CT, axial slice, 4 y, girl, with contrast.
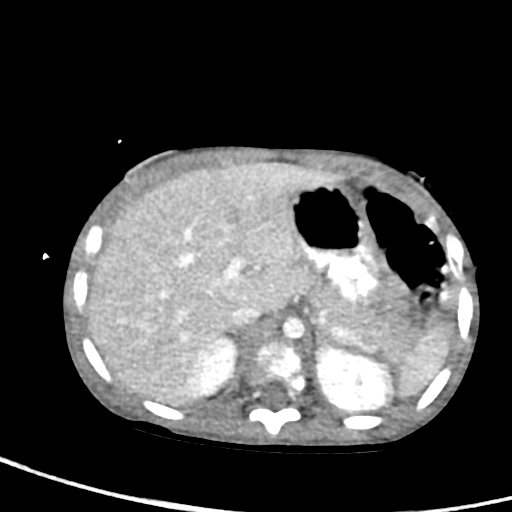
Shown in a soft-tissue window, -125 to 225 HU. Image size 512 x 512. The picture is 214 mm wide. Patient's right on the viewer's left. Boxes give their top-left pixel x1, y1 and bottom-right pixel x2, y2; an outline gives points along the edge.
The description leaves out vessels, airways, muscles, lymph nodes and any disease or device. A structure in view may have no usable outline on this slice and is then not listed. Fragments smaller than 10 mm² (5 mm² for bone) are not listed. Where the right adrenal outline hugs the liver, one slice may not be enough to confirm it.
Anatomy:
The liver is at outline [268, 162, 348, 177, 341, 181, 305, 182, 296, 186, 287, 197, 289, 230, 299, 258, 315, 283, 272, 313, 242, 326, 232, 325, 199, 349, 183, 386, 184, 393, 199, 401, 198, 404, 174, 407, 134, 391, 108, 367, 92, 338, 88, 323, 92, 277, 116, 220, 134, 201, 179, 174, 214, 166]. The right kidney is at x1=185 y1=337 x2=237 y2=399. Right adrenal gland: x1=225 y1=329 x2=238 y2=341. Spinal canal: x1=260 y1=381 x2=288 y2=410. The stomach is at outline [313, 183, 340, 186, 353, 198, 363, 216, 384, 283, 381, 300, 370, 309, 362, 311, 351, 305, 317, 277, 302, 259, 290, 223, 289, 202, 298, 188]. Pancreas at outline [319, 283, 322, 283, 352, 309, 389, 324, 420, 332, 419, 337, 393, 367, 378, 355, 364, 351, 353, 332, 332, 325, 316, 314, 312, 306, 312, 296]. The left adrenal gland is at x1=313 y1=320 x2=327 y2=346. Left kidney at outline [323, 346, 335, 346, 380, 362, 391, 378, 393, 394, 391, 404, 378, 409, 359, 411, 345, 410, 334, 405, 323, 393, 316, 375, 315, 355]. Large intestine at outline [368, 183, 378, 183, 400, 195, 437, 233, 450, 268, 450, 299, 443, 310, 419, 308, 388, 275, 356, 198, 358, 190]. The small intestine is at outline [388, 280, 418, 310, 430, 318, 429, 323, 423, 329, 415, 329, 386, 321, 368, 312, 379, 306, 384, 300, 386, 296, 386, 282]. Spleen at outline [438, 318, 448, 320, 452, 325, 447, 355, 437, 373, 422, 390, 412, 397, 400, 399, 398, 397, 400, 367, 426, 331]. The bones are at x1=74 y1=272 x2=86 y2=305; x1=84 y1=340 x2=109 y2=379; x1=86 y1=227 x2=101 y2=252; x1=145 y1=401 x2=181 y2=419; outline [259, 408, 266, 409, 272, 412, 278, 412, 285, 408, 293, 408, 299, 413, 299, 417, 295, 420, 284, 422, 276, 433, 271, 433, 268, 431, 262, 422, 259, 420, 252, 420, 250, 418, 251, 412]; x1=270 y1=348 x2=299 y2=378; x1=290 y1=377 x2=303 y2=389; x1=344 y1=416 x2=380 y2=429; x1=418 y1=370 x2=449 y2=408; x1=427 y1=217 x2=438 y2=231; x1=447 y1=236 x2=463 y2=276; x1=458 y1=288 x2=472 y2=337. The skin surface is at outline [214, 145, 323, 148, 368, 155, 418, 181, 447, 209, 475, 263, 480, 316, 467, 369, 449, 401, 429, 422, 400, 439, 370, 446, 236, 445, 185, 437, 125, 419, 109, 411, 92, 395, 72, 361, 63, 322, 64, 275, 74, 241, 101, 198, 138, 167, 161, 154, 186, 147].